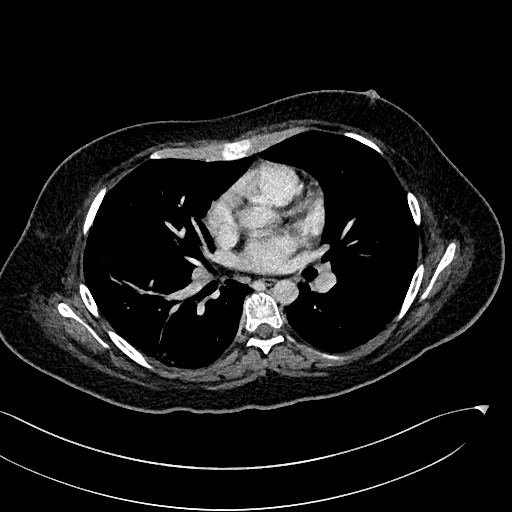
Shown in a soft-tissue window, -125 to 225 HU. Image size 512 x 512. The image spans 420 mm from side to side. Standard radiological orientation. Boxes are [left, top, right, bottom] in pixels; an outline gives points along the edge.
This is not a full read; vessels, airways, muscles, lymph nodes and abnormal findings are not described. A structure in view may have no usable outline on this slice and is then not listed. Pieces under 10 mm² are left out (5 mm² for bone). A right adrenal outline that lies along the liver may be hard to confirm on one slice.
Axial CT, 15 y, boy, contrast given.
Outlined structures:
- Right lung: outline 246,157 252,159 251,165 211,203 203,219 214,243 213,251 204,253 209,265 225,278 249,287 237,331 225,351 206,366 181,368 166,365 121,336 100,312 83,273 83,252 88,233 106,193 143,161 178,158 214,162 with a hole 195,260 210,270 211,280 197,293 181,300 175,299 172,294 191,281 with a hole 201,301 204,302 204,310 200,314 197,305; 164.4 cm²
- Heart: outline 264,161 307,173 318,184 323,200 323,227 314,257 301,268 285,274 251,273 220,263 215,257 214,238 205,223 206,214 214,202 246,172; 70.2 cm²
- Spinal canal: outline 262,323 269,324 272,328 271,333 267,336 261,336 255,331 256,328
- Left lung: outline 314,131 356,140 374,150 387,163 405,193 417,235 415,268 399,308 372,337 343,351 327,351 313,345 290,324 286,312 300,295 301,283 306,284 311,292 325,294 338,282 332,264 323,259 332,247 322,238 326,227 324,190 317,178 303,167 261,155 293,136 with a hole 354,216 354,224 340,242 339,235 345,221 with a hole 353,239 359,241 347,248 345,245 with a hole 355,251 371,255 365,258 355,254; [303, 267, 316, 280]; 126.9 cm²
- Esophagus: [264, 278, 276, 286]
- Bones: outline 61,303 65,304 82,321 85,322 95,334 106,344 106,346 99,342 91,332 78,320 73,317 63,316 58,309 58,305; outline 81,285 86,287 91,295 96,306 96,315 93,314 84,303 80,293; outline 102,190 105,191 101,201 91,223 85,232 84,224 90,207 94,199; outline 110,332 113,332 119,336 137,351 149,367 138,363 122,351 110,337; outline 235,143 238,143 240,145 249,145 246,149 243,149 240,152 244,154 242,156 226,158 223,154 226,146; outline 261,293 269,296 275,302 281,320 281,324 279,327 274,327 269,323 263,321 258,324 252,331 250,331 246,327 248,317 245,313 245,303 253,294 259,295; outline 280,335 283,338 283,340 271,345 266,353 259,346 247,344 251,338 257,340 268,340; outline 346,134 355,134 361,136 373,143 379,150; outline 420,266 422,266 423,268 423,273 419,287 408,308 400,316 402,306 410,287 412,278; outline 409,194 411,194 415,198 419,208 418,223 414,220 412,211 408,203; outline 451,244 454,246 453,256 451,260 437,274 429,291 423,297 422,296 429,286 442,258
- Skin surface: outline 317,90 374,92 405,111 426,130 490,206 503,236 503,271 491,301 466,330 396,371 346,393 272,409 244,409 230,413 148,413 121,407 44,373 1,342 1,265 20,238 46,181 69,155 101,136 128,126 162,120 221,118